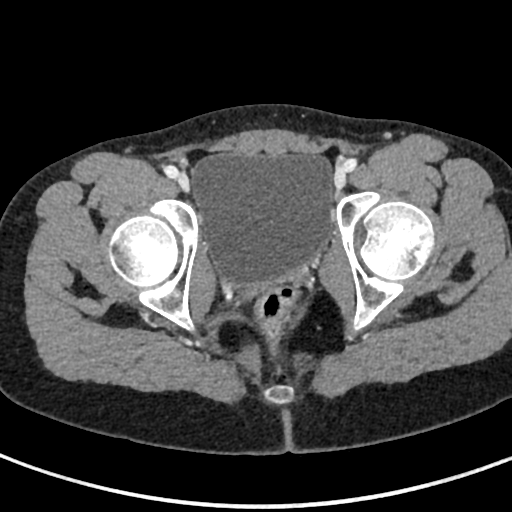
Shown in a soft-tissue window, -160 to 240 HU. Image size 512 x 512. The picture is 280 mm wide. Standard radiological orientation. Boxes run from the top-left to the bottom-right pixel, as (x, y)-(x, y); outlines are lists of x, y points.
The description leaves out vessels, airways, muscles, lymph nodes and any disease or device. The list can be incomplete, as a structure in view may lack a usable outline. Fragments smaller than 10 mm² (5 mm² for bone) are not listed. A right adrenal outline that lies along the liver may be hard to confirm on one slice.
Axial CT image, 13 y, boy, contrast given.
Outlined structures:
Urinary bladder: outline (219, 153) (322, 156) (329, 160) (332, 171) (331, 234) (327, 245) (315, 259) (285, 277) (259, 285) (235, 286) (220, 276) (206, 242) (191, 179) (192, 169) (201, 158). The rectum is at outline (276, 285) (298, 287) (302, 291) (302, 298) (285, 325) (279, 340) (275, 358) (273, 359) (266, 335) (254, 318) (253, 304) (260, 292). Right femoral head at outline (139, 216) (154, 217) (165, 223) (177, 247) (177, 258) (171, 272) (163, 280) (147, 286) (136, 285) (123, 278) (114, 268) (109, 256) (109, 243) (116, 229) (126, 220). The left femoral head is at outline (390, 201) (407, 202) (423, 211) (434, 231) (433, 246) (426, 261) (416, 273) (403, 279) (389, 279) (376, 274) (368, 268) (360, 255) (368, 235) (363, 224) (364, 218) (376, 206). Other bones at (104, 249)-(108, 256); outline (162, 200) (176, 200) (187, 204) (196, 217) (197, 241) (191, 265) (187, 300) (189, 318) (192, 324) (189, 329) (145, 305) (139, 298) (141, 292) (155, 289) (172, 280) (182, 264) (183, 236) (164, 216) (150, 210); outline (363, 192) (374, 192) (379, 198) (357, 219) (353, 226) (353, 252) (359, 266) (368, 278) (376, 277) (385, 282) (400, 284) (402, 290) (368, 323) (356, 329) (354, 324) (357, 306) (356, 283) (342, 241) (336, 211) (343, 198). Outer skin contour: outline (246, 104) (295, 104) (348, 117) (403, 120) (472, 140) (510, 162) (510, 401) (457, 425) (395, 443) (326, 455) (287, 454) (258, 458) (176, 453) (98, 437) (43, 419) (1, 395) (1, 209) (27, 180) (65, 156) (99, 142) (157, 130) (200, 114).